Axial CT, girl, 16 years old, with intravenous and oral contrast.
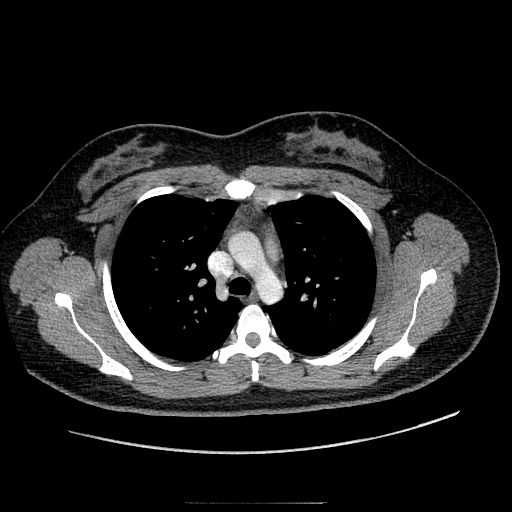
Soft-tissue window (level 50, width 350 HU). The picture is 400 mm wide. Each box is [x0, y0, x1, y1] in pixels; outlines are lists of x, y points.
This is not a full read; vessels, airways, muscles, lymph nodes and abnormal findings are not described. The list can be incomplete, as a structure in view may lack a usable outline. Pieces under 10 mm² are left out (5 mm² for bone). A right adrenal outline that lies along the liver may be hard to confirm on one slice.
Structures:
- Right breast: outline 138,124 167,124 203,132 213,138 215,154 200,163 136,173 115,183 79,209 61,210 52,203 50,194 54,177 75,152 107,132
- Right lung: outline 166,194 204,202 229,200 235,204 233,214 205,264 213,279 215,297 220,302 236,298 241,307 221,344 199,359 177,359 149,349 126,323 114,296 112,260 124,225 145,200 with a hole 192,261 197,264 194,270 181,269 with a hole 201,277 206,277 208,283 197,288 194,284 with a hole 190,293 194,295 192,302 187,298
- Esophagus: [241, 296, 256, 303]
- Left breast: outline 300,111 347,114 372,124 405,150 408,157 405,177 395,185 383,186 328,167 259,161 246,152 243,141 252,127 276,116
- Spinal canal: [246, 332, 260, 346]
- Left lung: outline 305,196 333,200 344,206 363,227 375,260 373,298 363,324 348,339 320,355 302,353 287,345 277,333 268,310 270,306 280,306 288,290 286,257 270,208 with a hole 305,275 312,279 307,284 303,281 with a hole 304,291 309,295 308,300 301,302 299,296 with a hole 315,295 318,306 312,313 311,302
- Bones: outline 57,293 65,293 71,298 71,308 77,324 85,333 93,339 107,356 127,368 131,375 131,379 125,378 121,375 106,373 100,369 103,364 101,353 94,344 78,330 74,323 72,313 65,306 59,306 55,302 55,295; outline 104,267 107,269 109,275 113,299 129,331 154,358 162,363 181,369 164,369 150,363 138,354 124,339 110,315 104,297 104,273 102,269; outline 159,187 170,187 172,191 168,193 152,195 140,201 138,200 146,192; outline 250,305 256,305 267,317 267,323 270,329 268,337 288,352 290,360 287,363 271,352 263,352 257,356 248,356 239,352 229,356 224,363 222,363 217,357 215,358 213,356 214,352 217,351 218,357 222,348 233,344 237,340 238,335 236,330 241,314 244,309 with a hole 251,331 256,332 260,336 261,340 255,348 250,347 245,342 246,335; [226, 180, 254, 198]; [251, 361, 258, 380]; [272, 329, 274, 334]; outline 372,321 374,323 373,326 364,342 351,355 339,363 333,365 314,365 308,361 324,358 342,348 357,336; outline 334,192 337,192 345,196 356,204 367,217 370,227 368,228 365,226 357,216 338,199; outline 430,269 433,269 436,272 436,280 433,283 428,284 422,290 417,299 412,330 410,330 407,334 407,342 414,350 406,357 399,355 389,357 377,369 374,369 375,359 378,355 398,342 406,331 405,329 410,324 409,321 414,313 414,301 416,299 420,287 420,277 425,271
- Skin surface: outline 305,111 342,112 374,124 459,187 485,216 497,250 499,287 485,331 460,363 435,381 384,401 298,413 241,414 235,417 152,416 111,411 65,395 28,370 14,338 1,291 1,232 71,155 101,134 134,124 169,124 211,134 230,134 275,116